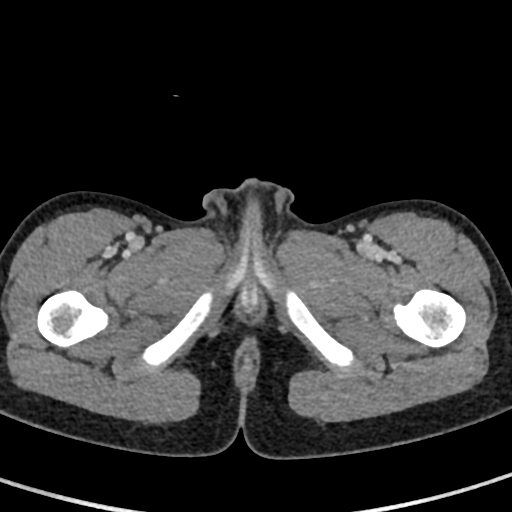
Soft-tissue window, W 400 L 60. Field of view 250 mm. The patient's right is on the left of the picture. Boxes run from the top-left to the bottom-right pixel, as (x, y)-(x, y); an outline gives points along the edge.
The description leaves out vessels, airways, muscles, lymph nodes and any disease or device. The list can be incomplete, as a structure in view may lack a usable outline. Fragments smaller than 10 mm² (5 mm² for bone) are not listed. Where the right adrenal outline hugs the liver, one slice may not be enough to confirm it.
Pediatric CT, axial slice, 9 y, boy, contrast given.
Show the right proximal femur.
Outline (66, 290) (75, 290) (91, 304) (102, 308) (108, 316) (109, 323) (93, 337) (69, 347) (60, 347) (43, 338) (36, 322) (43, 302) (49, 297); 7.1 cm².
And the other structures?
Gonads (testes): (206, 191)-(215, 200); (275, 190)-(286, 201)
Left proximal femur: outline (419, 289) (431, 289) (447, 294) (458, 302) (465, 311) (466, 318) (462, 332) (447, 345) (439, 348) (425, 345) (408, 336) (396, 324) (393, 314) (395, 305) (397, 303) (406, 304); 7.4 cm²
Other bones: outline (206, 293) (210, 294) (211, 297) (208, 305) (209, 308) (196, 328) (164, 361) (157, 365) (148, 363) (143, 357) (146, 349) (167, 335) (185, 317) (200, 297); outline (290, 292) (293, 292) (297, 296) (325, 332) (351, 352) (352, 359) (349, 364) (341, 366) (331, 362) (294, 323) (288, 312) (287, 305) (287, 295)
Skin surface: outline (248, 179) (267, 180) (282, 186) (290, 194) (297, 210) (314, 221) (330, 220) (396, 200) (435, 201) (469, 219) (510, 275) (510, 412) (450, 433) (388, 449) (290, 460) (263, 457) (242, 444) (200, 457) (130, 453) (61, 437) (1, 417) (0, 251) (1, 244) (30, 212) (61, 194) (102, 192) (141, 202) (172, 216) (188, 218) (199, 211) (203, 204) (201, 197) (207, 191)